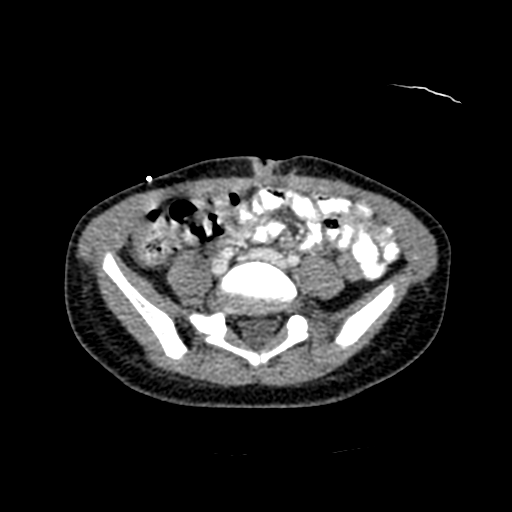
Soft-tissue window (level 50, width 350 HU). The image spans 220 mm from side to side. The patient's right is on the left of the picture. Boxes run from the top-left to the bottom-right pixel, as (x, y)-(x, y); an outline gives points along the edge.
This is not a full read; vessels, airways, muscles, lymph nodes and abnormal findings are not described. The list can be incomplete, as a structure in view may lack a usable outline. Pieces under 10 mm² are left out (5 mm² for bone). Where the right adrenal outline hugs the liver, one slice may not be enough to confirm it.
Axial CT image, girl aged 4, with intravenous and oral contrast.
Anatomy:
| Label | Position |
|---|---|
| Large intestine | outline (240, 188) (250, 188) (251, 199) (229, 214) (225, 225) (227, 231) (223, 236) (211, 243) (189, 249) (157, 267) (144, 267) (135, 259) (130, 236) (138, 223) (164, 199) (172, 195) (211, 196); (335, 253)-(361, 282); 11.3 cm² |
| Small intestine | outline (265, 187) (331, 194) (369, 203) (395, 231) (401, 246) (399, 257) (379, 277) (369, 279) (351, 251) (307, 253) (255, 245) (238, 237) (230, 228) (231, 217); 17.2 cm² |
| Bones | outline (108, 253) (111, 255) (129, 284) (142, 297) (162, 311) (172, 321) (175, 332) (186, 349) (179, 358) (175, 359) (166, 354) (152, 328) (105, 271) (103, 263); outline (217, 313) (221, 313) (224, 317) (226, 331) (223, 339) (234, 347) (258, 355) (270, 352) (287, 338) (287, 323) (294, 315) (299, 315) (306, 321) (307, 336) (284, 350) (272, 355) (264, 362) (261, 361) (254, 365) (245, 357) (208, 342) (206, 338) (209, 335) (200, 331) (190, 319) (194, 314) (209, 317); outline (252, 262) (269, 264) (280, 270) (294, 286) (296, 291) (295, 295) (291, 299) (283, 301) (277, 298) (266, 299) (248, 291) (228, 290) (225, 288) (223, 279) (227, 273) (237, 266); outline (390, 285) (393, 287) (393, 296) (391, 301) (365, 331) (349, 345) (342, 346) (337, 343) (336, 338) (347, 320) |
| Skin surface | outline (228, 156) (312, 156) (329, 160) (400, 192) (433, 216) (449, 243) (449, 285) (439, 328) (430, 344) (413, 362) (365, 391) (334, 403) (248, 409) (184, 406) (154, 399) (122, 383) (86, 351) (70, 324) (64, 295) (66, 253) (81, 218) (104, 199) (148, 178) (203, 160) |